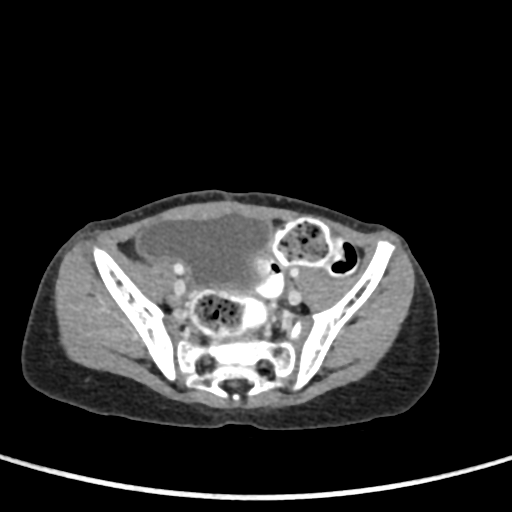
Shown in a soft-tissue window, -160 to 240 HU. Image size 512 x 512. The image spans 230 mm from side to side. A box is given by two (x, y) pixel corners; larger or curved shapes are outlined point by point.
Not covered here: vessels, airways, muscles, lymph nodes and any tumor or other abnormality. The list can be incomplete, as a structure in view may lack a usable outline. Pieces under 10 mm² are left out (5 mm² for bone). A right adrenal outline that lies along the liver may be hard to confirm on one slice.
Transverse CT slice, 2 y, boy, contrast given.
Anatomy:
Large bowel: outline (301, 216) (322, 220) (335, 235) (354, 243) (360, 252) (358, 268) (345, 277) (336, 277) (324, 267) (292, 265) (286, 271) (285, 286) (275, 311) (265, 324) (231, 336) (202, 332) (189, 314) (196, 295) (211, 289) (223, 289) (251, 298) (265, 279) (257, 270) (255, 261) (272, 248) (274, 231) (279, 225)
Bladder: outline (228, 210) (265, 218) (273, 229) (270, 248) (254, 261) (255, 270) (263, 280) (251, 295) (237, 294) (222, 287) (194, 289) (180, 261) (150, 260) (136, 251) (136, 235) (155, 220) (211, 216)
Bone: outline (96, 250) (105, 252) (139, 291) (161, 311) (162, 323) (174, 356) (175, 374) (172, 378) (167, 377) (160, 369) (141, 336) (106, 287) (94, 258); outline (182, 342) (196, 348) (207, 349) (212, 346) (238, 342) (288, 344) (294, 355) (293, 367) (286, 375) (279, 376) (275, 366) (267, 358) (260, 358) (251, 368) (263, 382) (270, 382) (272, 386) (253, 394) (251, 390) (254, 384) (248, 378) (226, 377) (218, 383) (224, 392) (221, 396) (208, 389) (198, 390) (188, 384) (189, 374) (181, 369) (177, 359) (178, 346) with a hole (207, 352) (218, 360) (220, 366) (204, 377) (199, 376) (193, 372) (193, 363) (199, 355); (292, 325)-(300, 335); outline (380, 242) (390, 244) (392, 251) (379, 281) (365, 301) (340, 328) (317, 370) (304, 384) (298, 387) (296, 383) (302, 350) (314, 325) (314, 316) (335, 305) (356, 284) (368, 267)
Body surface (skin): outline (197, 190) (281, 194) (331, 208) (396, 233) (421, 267) (433, 294) (437, 315) (437, 366) (422, 396) (404, 411) (380, 419) (321, 429) (268, 431) (246, 427) (198, 429) (146, 423) (86, 411) (37, 390) (22, 368) (22, 343) (36, 291) (59, 249) (77, 231) (92, 222) (160, 198)